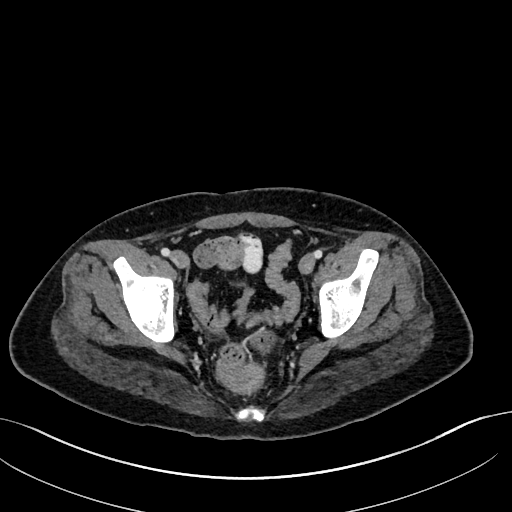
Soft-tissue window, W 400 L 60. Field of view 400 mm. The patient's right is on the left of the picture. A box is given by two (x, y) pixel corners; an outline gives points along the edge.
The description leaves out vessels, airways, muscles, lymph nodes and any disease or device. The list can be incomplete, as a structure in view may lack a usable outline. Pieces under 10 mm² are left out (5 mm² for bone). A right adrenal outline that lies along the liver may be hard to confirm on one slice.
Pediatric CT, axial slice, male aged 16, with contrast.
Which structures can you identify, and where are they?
| Structure | Location |
|---|---|
| Large intestine | outline (287, 238) (292, 241) (290, 248) (292, 258) (280, 272) (286, 281) (295, 282) (299, 288) (300, 307) (293, 321) (290, 323) (285, 321) (278, 326) (261, 323) (247, 329) (245, 322) (237, 325) (236, 320) (232, 319) (220, 334) (204, 327) (195, 316) (185, 292) (187, 284) (195, 276) (201, 282) (209, 283) (207, 304) (213, 303) (218, 312) (224, 306) (229, 313) (231, 312) (235, 308) (233, 303) (242, 296) (243, 288) (228, 284) (230, 280) (245, 281) (255, 290) (247, 304) (248, 312) (282, 305) (284, 297) (267, 286) (265, 272) (268, 255) |
| Small intestine | (192, 231)-(263, 273) |
| Rectum | (214, 342)-(266, 395); (248, 329)-(277, 355) |
| Bones | outline (121, 256) (140, 276) (157, 276) (171, 280) (174, 331) (170, 340) (156, 342) (145, 335) (132, 321) (123, 298) (120, 279) (113, 266) (115, 260); (238, 410)-(263, 420); outline (365, 249) (375, 250) (378, 258) (366, 290) (361, 311) (347, 330) (338, 336) (327, 337) (321, 329) (319, 291) (327, 282) (349, 277) (356, 268) (360, 254) |
| Skin surface | outline (266, 186) (293, 186) (346, 196) (375, 208) (402, 226) (427, 253) (457, 297) (473, 334) (469, 360) (440, 383) (374, 417) (324, 433) (283, 441) (207, 439) (134, 425) (83, 407) (39, 385) (16, 368) (8, 342) (20, 311) (54, 263) (91, 228) (130, 208) (178, 194) (230, 193) |